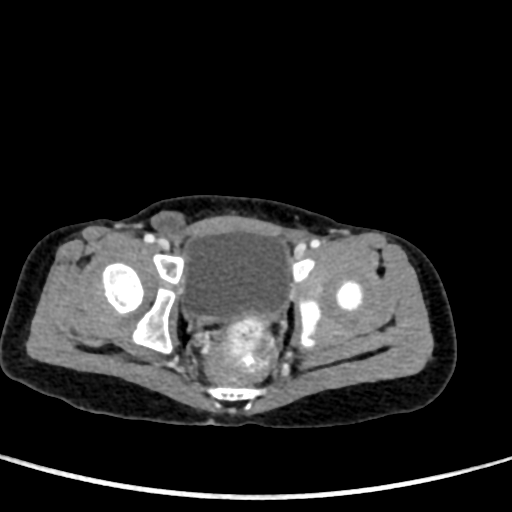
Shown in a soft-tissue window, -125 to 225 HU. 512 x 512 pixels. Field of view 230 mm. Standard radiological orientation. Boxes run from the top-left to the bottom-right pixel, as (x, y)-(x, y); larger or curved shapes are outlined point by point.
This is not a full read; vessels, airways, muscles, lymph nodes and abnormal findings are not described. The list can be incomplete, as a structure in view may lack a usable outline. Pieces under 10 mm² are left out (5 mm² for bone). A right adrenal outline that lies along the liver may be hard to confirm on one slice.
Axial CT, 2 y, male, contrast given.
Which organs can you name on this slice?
Urinary bladder, rectum, right proximal femur and left proximal femur.
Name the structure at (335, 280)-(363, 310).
Left proximal femur.
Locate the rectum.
Outline (256, 315) (264, 319) (277, 346) (277, 359) (272, 371) (261, 381) (248, 386) (219, 384) (209, 380) (203, 371) (202, 358) (213, 334) (227, 322).
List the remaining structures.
Urinary bladder: outline (233, 228) (271, 233) (284, 240) (290, 255) (290, 300) (274, 317) (254, 313) (211, 322) (187, 317) (181, 307) (187, 242) (197, 234)
Right proximal femur: (103, 263)-(143, 312)
Other bones: outline (160, 290) (167, 290) (172, 294) (172, 298) (168, 304) (169, 308) (165, 325) (169, 333) (171, 343) (169, 351) (166, 352) (138, 343) (134, 339) (134, 333) (139, 322) (154, 306) (158, 292); (154, 255)-(183, 282); (212, 388)-(253, 399); (294, 260)-(312, 280); (301, 302)-(319, 345)
Outer skin contour: outline (202, 194) (284, 202) (341, 222) (389, 232) (418, 248) (431, 262) (443, 284) (455, 327) (455, 365) (442, 391) (414, 411) (352, 425) (311, 429) (192, 427) (87, 412) (1, 374) (1, 317) (10, 303) (22, 266) (39, 241) (64, 226) (119, 218) (161, 200)